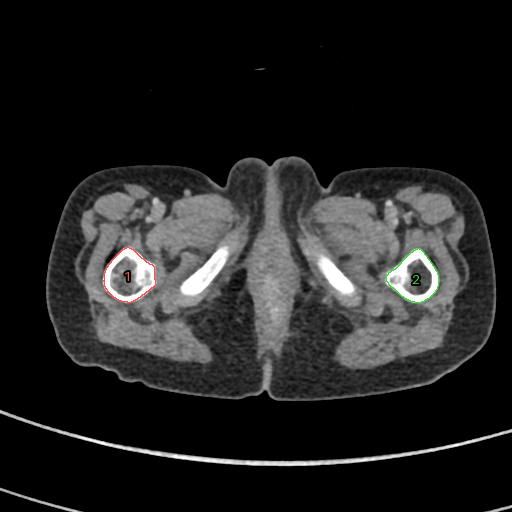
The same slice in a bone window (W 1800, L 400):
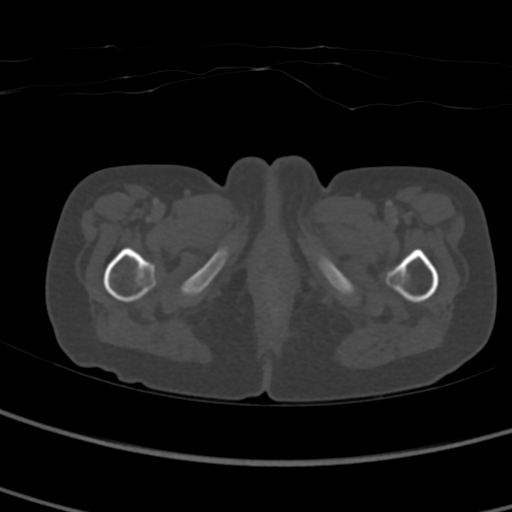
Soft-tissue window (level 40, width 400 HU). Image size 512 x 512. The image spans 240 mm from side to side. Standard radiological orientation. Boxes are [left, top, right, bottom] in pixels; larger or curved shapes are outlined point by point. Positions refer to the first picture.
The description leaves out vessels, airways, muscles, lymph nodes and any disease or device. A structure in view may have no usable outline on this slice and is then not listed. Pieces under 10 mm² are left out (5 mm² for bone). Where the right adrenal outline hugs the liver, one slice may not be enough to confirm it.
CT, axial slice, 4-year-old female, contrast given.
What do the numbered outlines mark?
1: right proximal femur
2: left proximal femur
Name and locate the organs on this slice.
- Right proximal femur: [103, 247, 155, 302]
- Left proximal femur: [386, 248, 438, 302]
- Other bones: outline 221,248 225,248 227,253 220,269 201,291 195,294 185,294 181,290 181,287 184,282 200,269; outline 323,257 329,260 349,281 353,288 351,292 343,293 329,281 320,266 320,260
- Outer skin contour: outline 279,158 300,159 325,177 360,168 409,166 439,170 464,183 483,212 495,270 493,324 479,350 459,367 427,385 386,395 326,402 282,401 268,397 215,399 171,393 81,365 68,356 49,317 46,274 62,210 83,180 109,168 149,164 183,166 219,177 246,159